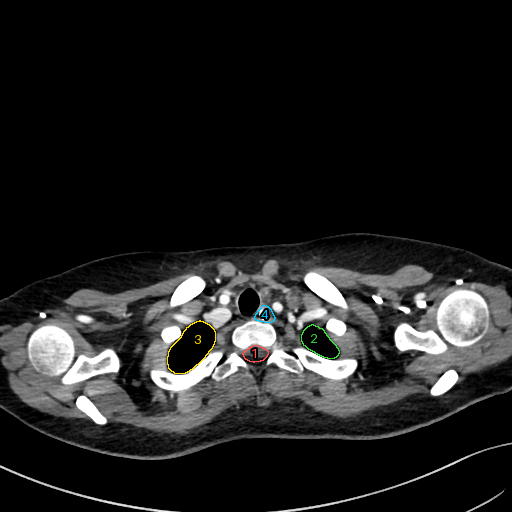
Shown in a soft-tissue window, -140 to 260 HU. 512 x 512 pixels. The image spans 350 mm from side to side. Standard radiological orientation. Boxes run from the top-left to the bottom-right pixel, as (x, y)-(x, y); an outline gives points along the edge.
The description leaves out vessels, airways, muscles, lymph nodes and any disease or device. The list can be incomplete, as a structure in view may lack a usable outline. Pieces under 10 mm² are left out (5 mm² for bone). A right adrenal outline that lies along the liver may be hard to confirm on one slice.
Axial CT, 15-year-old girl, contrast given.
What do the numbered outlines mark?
1: vertebral canal
2: left lung
3: right lung
4: esophagus
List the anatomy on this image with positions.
Right lung: (167, 320)-(215, 373)
Vertebral canal: (242, 345)-(268, 362)
Esophagus: (254, 305)-(275, 322)
Left lung: (301, 324)-(339, 358)
Bone: (27, 326)-(73, 377); outline (106, 350) (111, 350) (117, 357) (119, 366) (116, 371) (98, 373) (83, 380) (70, 384) (66, 384) (62, 381) (63, 377) (73, 366) (79, 356) (84, 355) (86, 357) (92, 358); outline (80, 396) (85, 396) (95, 406) (97, 410) (106, 419) (104, 423) (97, 423) (76, 405) (76, 400); outline (215, 352) (220, 352) (221, 356) (211, 372) (183, 390) (170, 390) (160, 387) (151, 376) (153, 370) (162, 370) (174, 375) (187, 374) (211, 353); (161, 326)-(180, 343); outline (192, 276) (197, 276) (204, 282) (203, 289) (191, 299) (174, 306) (171, 305) (171, 298) (176, 288) (182, 282); outline (233, 353) (235, 353) (244, 361) (245, 366) (238, 365) (236, 367) (236, 370) (227, 375) (223, 380) (215, 380) (212, 377) (212, 375) (226, 362) (230, 355); (232, 321)-(275, 348); outline (298, 348) (311, 352) (327, 360) (354, 360) (356, 365) (353, 371) (347, 376) (340, 379) (332, 379) (308, 369) (303, 364) (301, 365) (301, 369) (298, 368) (295, 371) (291, 371) (280, 367) (275, 362) (268, 363) (268, 358) (275, 349) (280, 349) (295, 360) (298, 360) (299, 358) (294, 351); outline (311, 272) (319, 274) (327, 279) (341, 294) (345, 301) (346, 307) (344, 308) (339, 305) (331, 303) (310, 289) (304, 279) (306, 275); (326, 318)-(346, 335); (395, 324)-(446, 353); outline (448, 370) (453, 370) (457, 374) (458, 377) (456, 381) (444, 392) (437, 395) (432, 394) (431, 390) (433, 386); (437, 290)-(490, 346)
Body surface (skin): outline (350, 233) (381, 234) (443, 244) (510, 266) (511, 390) (424, 427) (390, 437) (360, 440) (239, 439) (165, 459) (117, 457) (76, 447) (37, 431) (0, 408) (1, 298) (38, 280) (118, 254) (288, 244)